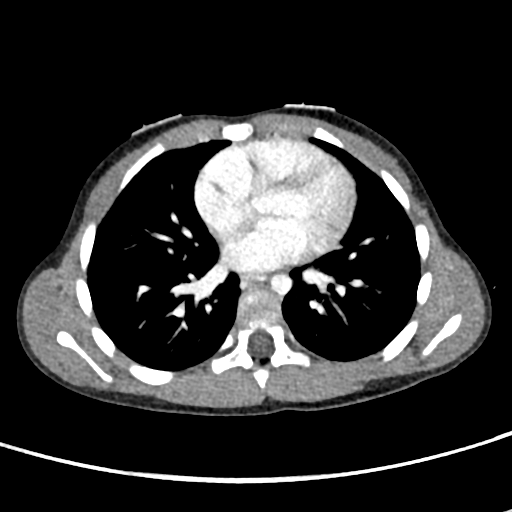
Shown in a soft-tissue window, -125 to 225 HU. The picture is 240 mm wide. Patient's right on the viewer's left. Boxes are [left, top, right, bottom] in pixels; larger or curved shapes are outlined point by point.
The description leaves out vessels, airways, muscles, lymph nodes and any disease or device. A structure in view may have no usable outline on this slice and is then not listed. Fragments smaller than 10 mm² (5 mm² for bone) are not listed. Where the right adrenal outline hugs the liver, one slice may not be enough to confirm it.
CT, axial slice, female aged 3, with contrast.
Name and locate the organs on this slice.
| Structure | Location |
|---|---|
| Right lung | outline 211,141 225,144 197,170 193,204 217,246 217,258 202,275 189,272 186,279 167,291 169,296 182,298 168,314 180,321 181,328 186,328 187,305 193,309 201,305 208,314 216,301 212,298 214,291 234,274 238,280 235,316 223,341 206,358 175,369 150,367 126,354 98,320 88,285 88,268 96,234 120,194 149,162 172,150 with a hole 171,212 192,232 191,240 171,221 with a hole 154,232 173,240 160,240 152,235 with a hole 144,283 151,289 138,297 137,287 |
| Left lung | outline 319,141 344,150 383,181 411,221 420,260 416,302 406,324 380,350 349,361 326,359 304,347 286,323 281,307 284,296 292,287 290,273 294,269 300,269 303,280 319,289 331,281 312,263 338,247 356,204 352,175 338,159 318,145 |
| Heart | outline 276,138 303,141 337,160 355,184 353,212 341,238 322,255 271,271 241,273 223,262 220,246 197,209 194,197 196,180 203,167 222,150 246,142 |
| Esophagus | [246, 273, 268, 281] |
| Skeleton | outline 61,331 68,333 77,345 93,362 104,373 110,376 111,380 107,381 103,379 90,364 75,350 60,344 57,340 57,335; [76, 280, 91, 315]; [80, 225, 94, 268]; [92, 327, 114, 356]; outline 158,144 162,146 163,150 149,159 121,187 126,173 132,166; [130, 365, 171, 385]; outline 260,321 264,321 269,327 279,326 283,331 283,341 287,347 292,352 305,356 309,364 289,363 278,366 273,365 271,357 276,350 274,339 273,336 259,323 247,337 246,352 251,358 251,366 245,368 237,365 219,373 214,372 212,369 212,362 230,354 236,348 238,345 238,334 240,331 250,330 250,322 253,323; [223, 124, 251, 140]; [224, 337, 231, 347]; [254, 369, 268, 387]; [314, 128, 342, 146]; [382, 171, 409, 208]; outline 413,321 417,323 417,326 408,342 391,359 385,360 383,354 385,348 407,325; [416, 225, 429, 258]; [417, 273, 431, 303]; outline 457,314 461,316 457,328 451,334 440,340 435,347 425,355 423,353 425,348 443,328 447,321 |
| Outer skin contour | outline 289,104 312,104 336,110 380,134 406,158 443,224 474,263 487,288 490,322 475,351 444,373 377,399 335,409 247,417 174,415 104,405 65,388 43,373 29,358 20,341 16,319 19,296 30,273 62,235 78,195 96,166 135,131 163,118 185,114 237,115 |